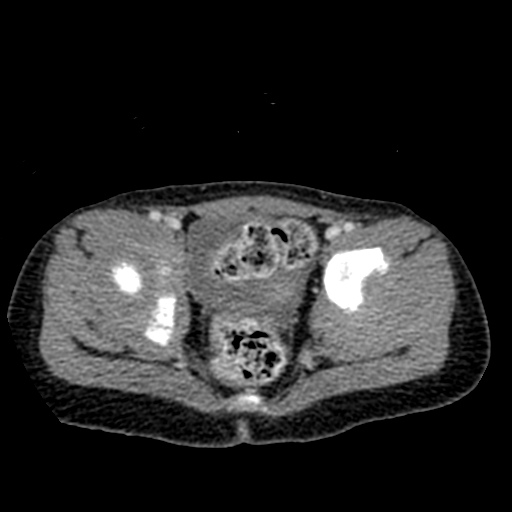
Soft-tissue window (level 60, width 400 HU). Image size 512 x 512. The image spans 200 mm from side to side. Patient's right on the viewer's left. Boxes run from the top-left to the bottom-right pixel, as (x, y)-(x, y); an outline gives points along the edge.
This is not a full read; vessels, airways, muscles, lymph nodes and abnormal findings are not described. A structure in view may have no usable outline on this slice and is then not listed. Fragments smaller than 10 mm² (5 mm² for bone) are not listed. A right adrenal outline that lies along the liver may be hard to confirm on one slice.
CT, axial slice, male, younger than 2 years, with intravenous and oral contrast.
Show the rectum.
Outline (216, 315) (269, 321) (281, 339) (286, 353) (285, 366) (276, 381) (243, 389) (230, 387) (220, 381) (209, 350) (209, 331).
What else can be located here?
- Large bowel: outline (288, 216) (305, 219) (317, 233) (318, 248) (309, 262) (289, 271) (277, 267) (262, 278) (226, 280) (215, 279) (210, 275) (212, 261) (241, 225) (256, 219) (271, 220)
- Bladder: outline (236, 214) (268, 214) (273, 217) (256, 217) (237, 226) (206, 267) (211, 279) (220, 282) (261, 280) (270, 277) (277, 269) (290, 273) (309, 265) (301, 301) (283, 333) (279, 333) (267, 317) (204, 311) (184, 286) (185, 242) (190, 224) (207, 216)
- Upper right femur: (109, 262)-(143, 296)
- Remaining bones: (146, 297)-(175, 345); outline (369, 248) (380, 249) (387, 267) (382, 273) (374, 269) (362, 280) (361, 292) (363, 299) (357, 306) (357, 309) (349, 311) (347, 308) (340, 307) (328, 297) (324, 283) (325, 271) (328, 262) (335, 254)
- Body surface (skin): outline (226, 180) (278, 181) (386, 200) (405, 206) (438, 228) (465, 261) (487, 318) (489, 353) (473, 387) (442, 407) (368, 423) (323, 439) (285, 444) (187, 447) (87, 429) (57, 415) (24, 363) (9, 318) (12, 290) (32, 247) (66, 215) (111, 196) (165, 185)